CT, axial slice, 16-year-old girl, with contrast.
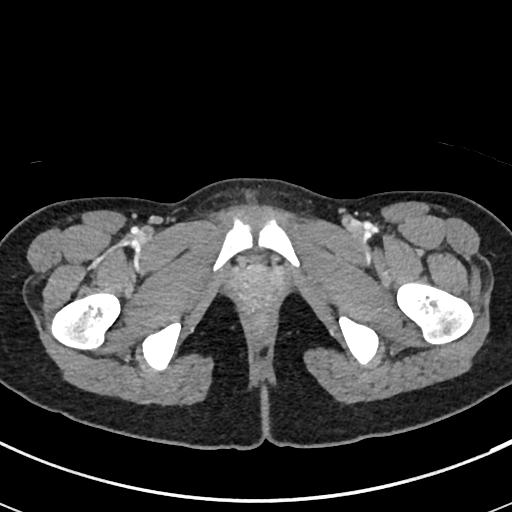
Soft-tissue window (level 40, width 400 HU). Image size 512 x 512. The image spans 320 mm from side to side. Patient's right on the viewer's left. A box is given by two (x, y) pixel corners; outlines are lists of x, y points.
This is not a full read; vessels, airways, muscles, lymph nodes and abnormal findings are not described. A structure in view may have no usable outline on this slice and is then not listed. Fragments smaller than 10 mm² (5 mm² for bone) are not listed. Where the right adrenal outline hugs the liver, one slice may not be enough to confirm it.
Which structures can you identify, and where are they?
[{"structure": "right proximal femur", "location": ["outline (102, 292) (114, 294) (121, 306) (118, 317) (104, 333) (104, 342) (95, 349) (79, 349) (59, 342) (51, 331) (52, 319) (56, 312) (71, 302)"]},
{"structure": "left proximal femur", "location": ["outline (410, 282) (430, 285) (464, 299) (471, 306) (474, 314) (474, 321) (469, 331) (449, 343) (435, 345) (427, 342) (422, 336) (421, 328) (398, 307) (396, 302) (398, 288) (402, 284)"]},
{"structure": "other bones", "location": ["(142, 323)-(180, 370)", "outline (237, 219) (244, 225) (247, 225) (249, 227) (252, 244) (250, 247) (247, 247) (236, 252) (215, 270) (213, 268) (220, 254) (226, 236) (234, 227) (234, 222)", "outline (272, 220) (275, 221) (275, 223) (284, 232) (289, 240) (295, 256) (299, 262) (297, 266) (274, 249) (270, 247) (261, 246) (258, 243) (261, 230)", "outline (341, 317) (346, 317) (357, 324) (368, 327) (377, 336) (378, 345) (376, 351) (365, 364) (360, 363) (350, 351) (339, 324) (339, 320)"]},
{"structure": "skin surface", "location": ["outline (232, 178) (277, 179) (336, 198) (356, 198) (398, 190) (449, 192) (468, 198) (492, 213) (511, 230) (510, 387) (456, 415) (387, 437) (313, 449) (264, 443) (249, 449) (220, 450) (189, 449) (108, 433) (46, 411) (1, 387) (2, 236) (31, 213) (56, 202) (101, 196) (172, 202) (214, 182)"]}]